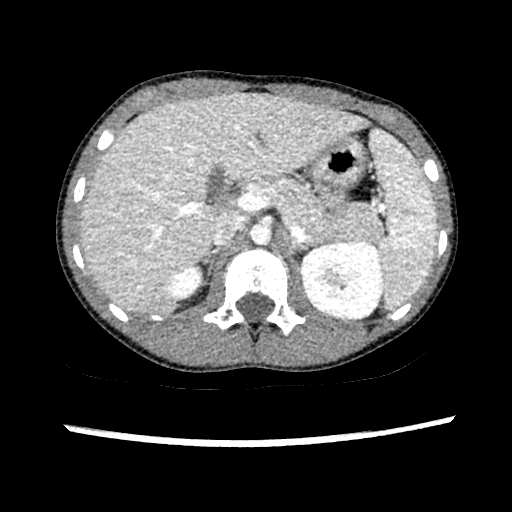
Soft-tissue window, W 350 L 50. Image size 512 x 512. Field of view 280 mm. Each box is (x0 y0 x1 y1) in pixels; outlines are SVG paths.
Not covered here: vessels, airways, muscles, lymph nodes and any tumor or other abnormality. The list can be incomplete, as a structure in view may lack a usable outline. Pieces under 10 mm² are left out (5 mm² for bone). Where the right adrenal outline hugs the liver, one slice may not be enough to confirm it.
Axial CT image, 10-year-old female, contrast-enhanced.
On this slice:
- Vertebral canal: (235 292 274 322)
- Liver: outline M231 93L286 96L346 110L371 123L339 138L308 164L279 175L240 181L215 163L205 180L203 199L221 212L243 217V226L214 251L171 273L163 281V293L175 303L172 313L167 316L130 313L101 293L84 263L80 214L90 180L122 130L141 113L170 102Z
- Gallbladder: (204 164 233 203)
- Spleen: outline M372 128L390 134L412 155L431 192L437 222L435 251L426 276L411 295L391 311L381 309L383 279L378 245L389 230L384 191L376 179L369 147Z
- Stomach: (308 136 366 190)
- Pancreas: outline M288 175L300 179L321 202L325 214L334 220H343L354 201L369 204L384 226V234L377 245L361 240L311 244L300 225L281 214L275 192L270 188L258 186L261 180Z
- Small bowel: (316 189 349 218)
- Right kidney: (164 266 202 299)
- Left kidney: outline M341 242L369 244L374 247L379 258V302L370 314L353 320L329 315L314 306L305 293L301 279L300 268L306 254L320 246Z
- Bone: (73 245 83 267); (74 178 85 201); (98 131 113 149); (109 304 127 321); outline M258 249L280 259L286 269L288 307L304 319L286 334L276 323L267 319L275 308V302L260 290H247L236 300L235 307L243 318L241 321L222 329L217 324L204 320V316L216 312L223 305L226 289L225 276L234 258L245 251Z; (391 303 410 319); (423 160 438 180); (437 230 447 253)
- Body surface (skin): outline M190 70L328 80L390 100L407 110L423 126L441 152L449 171L458 233L449 274L432 304L416 323L381 347L327 369L290 372L242 368L195 373L150 361L118 341L91 317L66 279L56 243V212L68 165L91 126L124 92L145 80Z